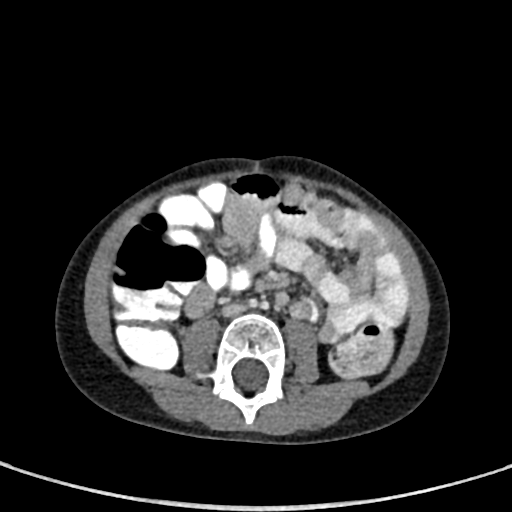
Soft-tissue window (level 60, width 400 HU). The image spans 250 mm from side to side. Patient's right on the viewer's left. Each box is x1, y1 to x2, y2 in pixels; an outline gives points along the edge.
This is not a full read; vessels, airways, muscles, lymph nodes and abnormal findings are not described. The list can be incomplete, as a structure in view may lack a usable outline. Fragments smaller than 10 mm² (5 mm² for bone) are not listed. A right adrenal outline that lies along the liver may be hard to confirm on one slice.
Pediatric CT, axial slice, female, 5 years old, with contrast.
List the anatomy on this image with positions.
Large intestine at outline [150, 211, 159, 212, 166, 218, 165, 236, 169, 241, 195, 246, 206, 260, 205, 275, 186, 296, 173, 325, 179, 356, 170, 370, 140, 365, 122, 350, 116, 339, 111, 310, 116, 250, 130, 227]; outline [369, 321, 383, 322, 393, 333, 394, 350, 389, 363, 380, 373, 375, 375, 362, 377, 342, 377, 337, 375, 328, 363, 330, 348, 351, 336]. Small intestine: outline [254, 172, 312, 186, 321, 198, 357, 210, 374, 224, 395, 256, 407, 289, 407, 307, 398, 327, 391, 327, 380, 319, 369, 319, 346, 337, 323, 343, 317, 339, 322, 325, 320, 320, 311, 322, 294, 318, 286, 305, 276, 303, 269, 289, 255, 291, 252, 287, 219, 291, 212, 310, 196, 319, 184, 314, 187, 298, 208, 273, 208, 258, 200, 247, 189, 241, 169, 239, 168, 218, 157, 208, 158, 203, 169, 194, 195, 194, 203, 184, 229, 183, 237, 176]. Skeleton: outline [252, 314, 266, 318, 277, 328, 283, 344, 283, 371, 280, 380, 281, 395, 274, 401, 260, 406, 252, 421, 248, 422, 233, 402, 222, 398, 214, 391, 212, 375, 217, 367, 220, 345, 229, 326, 237, 319] with a hole [251, 355, 267, 366, 269, 378, 266, 388, 261, 393, 246, 399, 234, 389, 231, 370, 240, 358]. Outer skin contour: outline [278, 155, 315, 160, 353, 179, 395, 212, 431, 254, 447, 293, 449, 341, 441, 371, 424, 400, 400, 420, 377, 431, 304, 445, 212, 440, 175, 434, 120, 418, 92, 402, 66, 372, 55, 332, 60, 284, 84, 237, 128, 196, 184, 165, 217, 157].